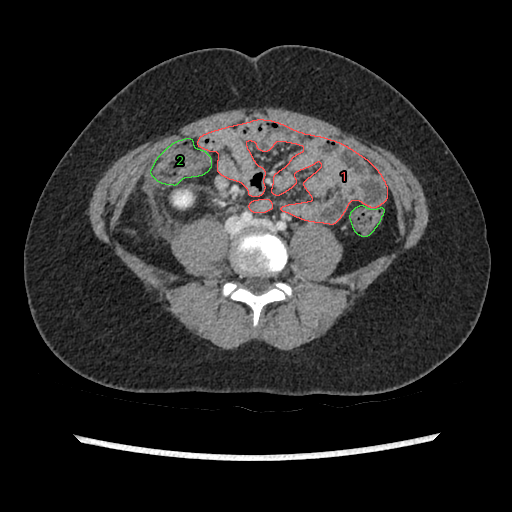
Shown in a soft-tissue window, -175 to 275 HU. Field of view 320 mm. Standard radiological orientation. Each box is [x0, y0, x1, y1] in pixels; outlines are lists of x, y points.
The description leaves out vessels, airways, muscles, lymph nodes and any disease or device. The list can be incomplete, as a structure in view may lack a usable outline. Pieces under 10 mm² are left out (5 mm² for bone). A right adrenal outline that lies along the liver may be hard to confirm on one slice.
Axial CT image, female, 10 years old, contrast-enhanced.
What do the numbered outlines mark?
1: small intestine
2: large intestine
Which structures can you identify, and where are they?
- Small intestine: outline 257,119 278,122 352,149 381,174 387,186 386,200 376,207 352,200 333,224 304,220 282,211 282,206 312,199 303,182 321,166 318,161 297,171 294,174 296,183 291,188 279,195 273,194 274,174 303,150 301,145 285,141 277,141 267,151 258,149 253,141 246,142 253,159 265,171 263,193 249,195 240,182 217,171 218,154 198,146 197,141 208,132; outline 258,199 269,199 272,203 272,208 265,212 251,211 248,207 249,203 253,200
- Large intestine: outline 185,138 192,139 196,148 205,151 210,156 211,167 204,174 185,177 175,185 157,181 150,173 155,160 172,143; outline 359,205 363,205 370,209 376,209 380,207 384,209 383,215 379,223 374,230 367,236 361,236 357,234 354,231 349,218 350,212
- Right kidney: outline 183,186 191,186 195,188 199,194 199,198 193,207 186,210 177,210 171,206 168,200 168,195 174,188
- Bones: outline 227,283 235,284 236,286 233,290 234,291 241,288 255,296 260,296 274,288 278,289 279,288 276,285 278,283 282,283 288,286 291,290 291,293 288,295 285,292 283,299 271,301 263,305 257,323 254,325 254,311 251,306 244,301 233,299 231,297 233,293 232,291 227,295 224,294 224,286; outline 265,234 275,236 283,244 285,248 286,260 283,267 279,270 269,270 265,264 267,260 264,257 258,260 262,255 259,249 256,248 250,252 248,249 244,251 239,248 241,242 245,237
- Skin surface: outline 285,45 327,50 379,76 413,105 462,168 481,207 490,251 487,291 471,332 445,360 418,380 400,389 372,396 205,391 133,393 105,387 78,374 55,354 38,331 24,281 28,229 36,204 54,169 101,109 150,68 195,50 226,48 257,54